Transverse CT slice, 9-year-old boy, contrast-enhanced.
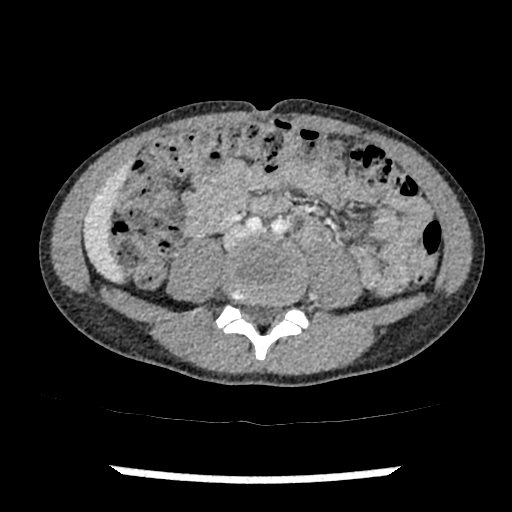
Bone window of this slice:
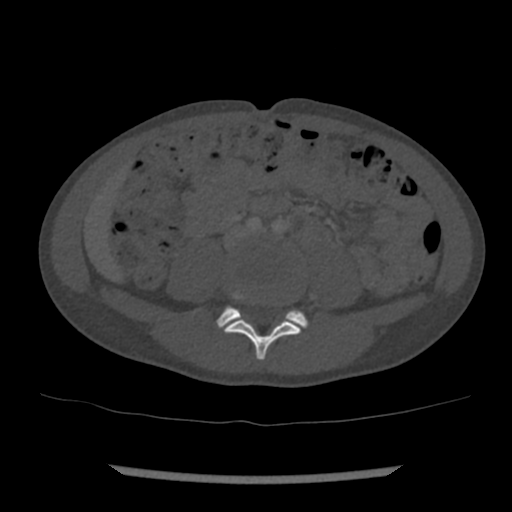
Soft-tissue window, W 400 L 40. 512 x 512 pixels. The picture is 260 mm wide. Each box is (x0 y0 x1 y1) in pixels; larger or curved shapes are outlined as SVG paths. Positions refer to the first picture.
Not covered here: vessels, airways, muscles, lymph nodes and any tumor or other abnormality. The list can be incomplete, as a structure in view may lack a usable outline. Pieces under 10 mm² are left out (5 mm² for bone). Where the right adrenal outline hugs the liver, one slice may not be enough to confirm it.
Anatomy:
Liver: outline M127 161H129V166L106 222L108 247L123 274V280L115 282L101 274L90 261L85 246L84 223L88 210L99 190L114 172Z
Small intestine: outline M214 152L241 159L250 166L256 162H279L292 155L302 160L338 159L359 173L363 188L372 196L423 198L432 213L406 257L409 283L389 297L377 295L362 284L361 268L350 252L351 247L356 244L370 245L378 251L383 248V242L371 234L374 223L371 213L376 206L366 201L349 200L340 211L319 195L298 189H275L289 202L285 211L265 218L242 210L220 231L186 236V204L181 193L196 191L190 180L191 174L202 159Z; (289 212 333 248)
Large intestine: outline M271 118L322 132L329 139L346 145L370 143L380 146L401 172L414 178L421 192L415 196L370 193L363 184L362 171L345 154L323 159L316 156L305 159L289 154L279 160L259 161L220 150L212 151L185 176L168 177L169 185L178 192L184 205L181 240L165 261L161 283L154 289L139 286L114 256L108 225L128 172L144 148L156 139L179 132Z; (408 218 442 283)
Bones: outline M227 306L237 309L242 319L251 324L255 331L261 336L269 334L285 319V315L291 310L300 311L304 315L308 324L304 328L301 326V331L298 334L282 336L273 341L268 346L265 357L261 360L256 357L255 347L246 335L236 332L226 333L222 327H218L216 321Z
Skin surface: outline M294 99L347 108L399 131L436 158L471 202L483 236L481 274L468 304L439 338L406 361L371 373L304 386L233 385L204 381L120 355L87 337L62 314L42 275L40 235L56 194L87 158L135 126L188 104L233 100L268 107Z